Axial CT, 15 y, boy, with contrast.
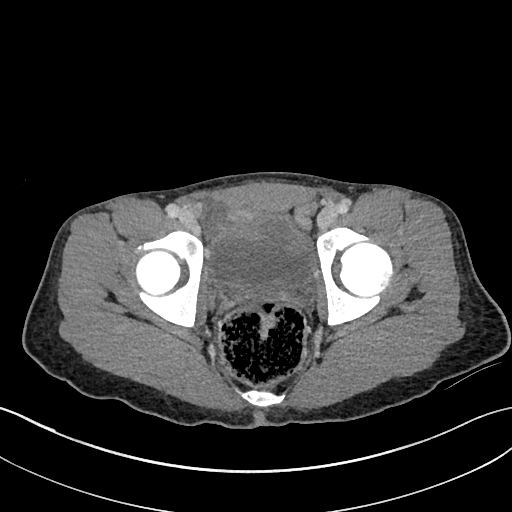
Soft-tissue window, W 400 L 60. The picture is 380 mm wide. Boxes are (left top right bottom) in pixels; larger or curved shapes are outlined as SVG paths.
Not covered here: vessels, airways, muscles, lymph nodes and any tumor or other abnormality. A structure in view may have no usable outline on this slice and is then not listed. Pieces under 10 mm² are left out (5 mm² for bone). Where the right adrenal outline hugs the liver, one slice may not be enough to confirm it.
Anatomy:
[{"structure": "right femoral head", "location": ["(136 250 180 294)"]},
{"structure": "urinary bladder", "location": ["outline M271 215L289 219L299 232L310 238L312 263L309 288L306 291L276 285L236 288L210 282L206 277V268L212 241L221 234L249 228Z"]},
{"structure": "rectum", "location": ["outline M259 299L297 305L305 314L308 328L307 352L301 367L287 380L266 389L251 388L234 380L219 359L216 343L218 320L236 306Z"]},
{"structure": "small intestine", "location": ["(218 209 255 229)"]},
{"structure": "large intestine", "location": ["(293 201 317 232)"]},
{"structure": "left femoral head", "location": ["(340 243 392 296)"]},
{"structure": "other bones", "location": ["outline M174 231H184L195 236L201 242L203 249L196 311L192 326H183L163 318L149 308L140 297V294L143 293L152 298H162L187 283L190 270L184 258L165 247L138 249L146 242L160 239Z", "(242 391 283 406)", "outline M337 227H346L366 238L354 241L344 248L335 251L330 266L334 283L339 289L356 298L369 299L377 296L379 300L371 309L359 317L331 325L328 323L327 295L318 255L317 240L322 234Z"]},
{"structure": "outer skin contour", "location": ["outline M256 172H293L358 185L398 186L443 202L461 225L471 263L480 282L510 323V350L470 373L440 384L421 397L370 417L247 429H228L207 423L179 425L115 399L90 397L48 373L27 353L22 340L26 315L54 239L73 214L126 194L169 190L213 178Z"]}]